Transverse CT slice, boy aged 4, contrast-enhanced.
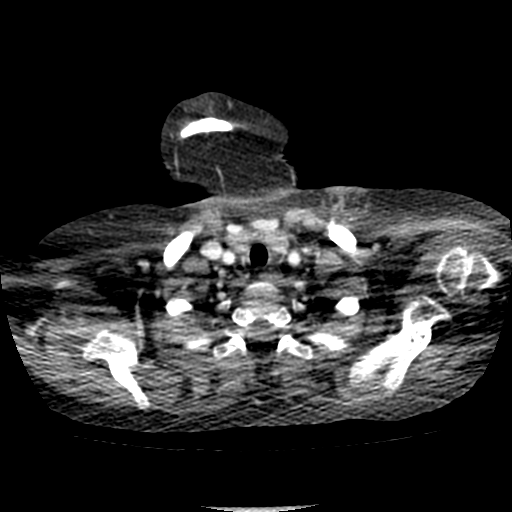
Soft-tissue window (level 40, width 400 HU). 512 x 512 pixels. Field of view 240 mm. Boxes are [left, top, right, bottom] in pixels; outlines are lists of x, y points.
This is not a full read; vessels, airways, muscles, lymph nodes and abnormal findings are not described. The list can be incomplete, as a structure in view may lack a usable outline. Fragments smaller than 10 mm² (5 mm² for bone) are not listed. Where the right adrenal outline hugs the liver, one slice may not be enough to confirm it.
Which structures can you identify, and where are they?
Spinal canal: outline 257,323 267,323 275,329 277,338 272,347 263,350 257,350 249,345 246,338 247,332 253,324
Esophagus: [258, 267, 284, 281]
Skeleton: outline 103,330 110,334 127,338 133,344 136,352 136,360 128,367 128,370 136,385 145,396 147,404 139,403 134,398 133,394 117,381 112,375 109,364 105,359 101,357 93,357 90,352 86,353 83,349 96,338 99,332; outline 184,234 188,234 190,237 187,248 172,265 167,265 164,260 164,251 167,245 171,241; [166, 299, 190, 316]; outline 206,118 215,118 223,120 227,122 230,125 230,127 226,130 199,131 186,136 183,136 181,134 182,130 190,123; [190, 338, 208, 348]; [214, 332, 245, 359]; [219, 300, 229, 311]; outline 251,302 270,303 279,308 284,308 289,316 289,320 282,326 275,326 272,323 256,319 249,323 247,326 242,326 233,319 234,313 239,308 245,307; [253, 282, 268, 286]; [278, 335, 311, 357]; [293, 301, 303, 310]; [310, 333, 341, 350]; outline 333,225 341,225 345,227 353,235 355,239 355,249 353,252 344,250 330,238 330,228; [337, 298, 357, 314]; outline 422,293 430,299 438,301 446,308 448,315 432,323 429,341 425,348 411,360 395,390 388,394 388,390 384,386 392,366 397,361 396,356 392,354 388,354 379,361 368,376 353,383 350,378 352,367 364,356 400,332 404,311 413,298; outline 457,248 464,250 468,256 475,252 482,253 497,275 496,279 486,286 479,295 470,296 460,293 446,294 437,286 436,269 443,258 450,251
Outer skin contour: outline 205,93 231,96 277,117 287,131 289,157 295,169 312,186 446,190 483,202 510,219 510,300 489,358 467,391 437,409 399,420 360,419 185,433 144,433 90,425 67,417 47,402 22,359 8,308 1,298 1,247 28,249 63,224 106,208 183,200 187,190 169,174 162,160 162,129 177,105